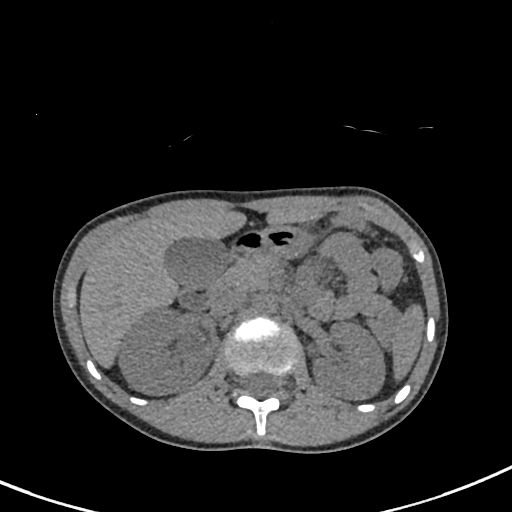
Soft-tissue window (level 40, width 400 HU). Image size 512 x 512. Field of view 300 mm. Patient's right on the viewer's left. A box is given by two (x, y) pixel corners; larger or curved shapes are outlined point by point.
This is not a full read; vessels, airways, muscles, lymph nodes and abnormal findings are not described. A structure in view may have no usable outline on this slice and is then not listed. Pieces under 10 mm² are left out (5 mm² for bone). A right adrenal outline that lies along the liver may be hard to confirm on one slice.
CT, axial slice, 14 y, girl.
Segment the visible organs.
- Liver: outline (206, 212) (241, 212) (247, 221) (235, 232) (221, 238) (181, 235) (170, 239) (161, 250) (160, 261) (167, 275) (179, 286) (173, 300) (141, 315) (119, 340) (111, 366) (107, 368) (100, 364) (85, 341) (80, 320) (82, 284) (100, 248) (117, 231) (135, 220); (266, 209)-(325, 223)
- Right kidney: outline (164, 307) (209, 316) (219, 345) (205, 372) (194, 382) (169, 394) (140, 393) (120, 372) (118, 351) (124, 336) (139, 319)
- Gallbladder: (163, 237)-(225, 284)
- Duodenum: outline (251, 230) (259, 232) (266, 248) (265, 252) (260, 255) (239, 258) (228, 265) (218, 278) (218, 283) (222, 289) (215, 296) (207, 309) (190, 310) (183, 308) (178, 303) (178, 293) (180, 289) (184, 286) (199, 284) (212, 276) (222, 265) (233, 240) (240, 234)
- Pancreas: (220, 257)-(284, 289)
- Spinal canal: (245, 370)-(277, 397)
- Stomach: (261, 225)-(314, 259); (330, 212)-(366, 232)
- Small intestine: outline (334, 232) (353, 234) (369, 254) (371, 270) (378, 281) (375, 292) (391, 301) (376, 315) (367, 317) (358, 313) (347, 319) (317, 320) (290, 293) (288, 286) (295, 268) (316, 252) (323, 240)
- Left kidney: outline (339, 321) (354, 324) (369, 332) (383, 352) (384, 382) (381, 389) (370, 397) (357, 400) (340, 399) (326, 392) (314, 381) (312, 370) (314, 359) (333, 356) (341, 350) (330, 333) (332, 326)
- Large intestine: outline (391, 305) (395, 306) (401, 312) (402, 315) (392, 334) (390, 350) (385, 351) (379, 339) (368, 325) (367, 319) (375, 318) (384, 308); (372, 247)-(403, 293)
- Spleen: (392, 303)-(424, 382)
- Skeleton: (87, 361)-(100, 378); (131, 398)-(145, 404); (235, 317)-(278, 340); outline (243, 395) (249, 396) (258, 402) (262, 402) (272, 397) (274, 397) (278, 401) (279, 404) (277, 408) (274, 410) (270, 410) (265, 416) (265, 432) (263, 434) (259, 434) (257, 431) (258, 429) (256, 417) (253, 411) (249, 408) (241, 407) (237, 403) (238, 398); (358, 405)-(373, 412); (395, 386)-(409, 402); (414, 252)-(423, 261); (427, 318)-(434, 340)
- Outer skin contour: outline (321, 186) (359, 186) (385, 195) (422, 229) (439, 260) (447, 298) (445, 348) (426, 393) (400, 422) (369, 441) (325, 453) (187, 449) (158, 441) (136, 430) (105, 408) (81, 384) (60, 346) (52, 297) (62, 256) (85, 224) (112, 208) (165, 192)